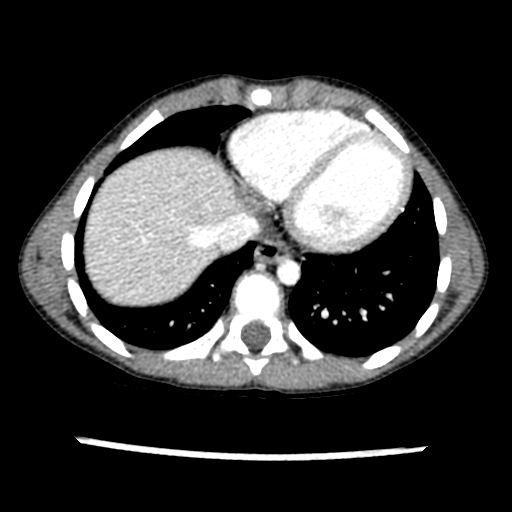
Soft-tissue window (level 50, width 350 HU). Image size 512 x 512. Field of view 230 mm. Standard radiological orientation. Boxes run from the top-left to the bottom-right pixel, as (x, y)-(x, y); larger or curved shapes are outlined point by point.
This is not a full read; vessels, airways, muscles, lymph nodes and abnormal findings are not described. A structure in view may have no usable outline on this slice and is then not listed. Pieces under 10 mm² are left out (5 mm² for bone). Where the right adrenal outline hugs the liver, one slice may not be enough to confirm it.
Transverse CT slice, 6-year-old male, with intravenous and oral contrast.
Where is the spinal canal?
At (242, 322)-(269, 348).
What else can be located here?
Right lung: outline (80, 228) (83, 271) (95, 292) (106, 303) (117, 307) (141, 309) (171, 303) (186, 293) (215, 261) (249, 243) (254, 246) (252, 263) (236, 277) (225, 307) (204, 333) (170, 348) (143, 347) (114, 334) (90, 307) (76, 265) (75, 246); outline (230, 105) (245, 108) (249, 114) (223, 130) (219, 134) (217, 145) (213, 150) (194, 144) (169, 145) (145, 151) (114, 166) (115, 160) (123, 151) (170, 116) (208, 106)
Liver: outline (171, 148) (192, 148) (208, 153) (243, 210) (231, 213) (211, 229) (216, 257) (177, 295) (150, 305) (115, 303) (97, 290) (86, 266) (85, 239) (92, 206) (100, 188) (116, 170) (143, 155)
Heart: outline (310, 107) (336, 108) (359, 116) (385, 134) (405, 154) (410, 164) (411, 184) (397, 216) (379, 235) (351, 251) (325, 253) (305, 249) (285, 239) (247, 202) (226, 164) (224, 141) (235, 125) (269, 112)
Esophagus: (256, 241)-(289, 262)
Left lung: outline (417, 175) (431, 199) (438, 242) (435, 289) (428, 306) (407, 334) (369, 354) (347, 356) (321, 349) (301, 333) (288, 310) (289, 296) (301, 277) (303, 262) (310, 254) (352, 254) (376, 240) (404, 211)
Bones: (61, 233)-(73, 269); (68, 279)-(86, 315); (74, 177)-(93, 216); (91, 324)-(129, 356); outline (155, 110) (158, 111) (162, 119) (150, 127) (128, 146) (121, 148) (122, 143) (126, 137); outline (220, 320) (223, 325) (223, 331) (210, 347) (204, 357) (181, 360) (168, 359) (165, 357) (165, 354) (168, 352) (189, 344) (205, 335); outline (256, 275) (264, 276) (277, 288) (278, 305) (273, 315) (281, 324) (282, 339) (287, 347) (283, 351) (264, 355) (262, 351) (271, 339) (271, 332) (268, 325) (261, 319) (256, 318) (244, 324) (240, 330) (240, 339) (248, 351) (246, 354) (236, 350) (223, 350) (221, 348) (222, 342) (230, 331) (233, 318) (239, 313) (235, 302) (237, 288) (243, 280); (244, 358)-(267, 374); (251, 89)-(271, 105); (288, 323)-(321, 359); (364, 346)-(400, 368); outline (371, 109) (377, 112) (402, 137) (408, 148) (407, 152) (403, 151) (383, 131) (366, 117) (366, 113); (416, 304)-(438, 336); (434, 198)-(446, 234); (437, 257)-(451, 291)
Skin surface: outline (209, 74) (337, 78) (381, 98) (416, 131) (467, 206) (487, 253) (487, 276) (478, 299) (442, 342) (380, 380) (326, 395) (296, 397) (265, 391) (196, 391) (127, 374) (72, 344) (40, 317) (28, 301) (18, 274) (20, 250) (36, 218) (86, 154) (134, 108) (172, 85)